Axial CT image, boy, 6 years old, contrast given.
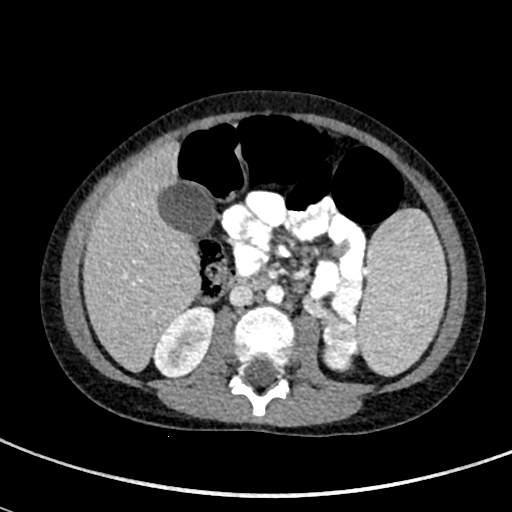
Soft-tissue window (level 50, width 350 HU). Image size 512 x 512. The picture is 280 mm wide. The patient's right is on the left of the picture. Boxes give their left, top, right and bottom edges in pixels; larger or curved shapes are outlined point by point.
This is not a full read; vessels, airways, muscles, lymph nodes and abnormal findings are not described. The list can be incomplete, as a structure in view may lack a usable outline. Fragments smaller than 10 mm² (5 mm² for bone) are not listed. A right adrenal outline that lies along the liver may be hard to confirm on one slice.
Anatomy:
Liver: outline (171, 141) (177, 142) (176, 176) (157, 190) (153, 208) (167, 229) (182, 236) (193, 247) (196, 290) (187, 307) (162, 332) (147, 364) (134, 372) (110, 355) (94, 329) (84, 296) (84, 257) (92, 224) (106, 195) (139, 161); 48.9 cm²
Gallbladder: outline (173, 182) (192, 184) (201, 189) (210, 199) (215, 211) (215, 219) (210, 228) (204, 233) (197, 236) (181, 234) (168, 227) (158, 216) (155, 206) (156, 196) (164, 186); 7.6 cm²
Spleen: outline (404, 208) (422, 210) (433, 227) (446, 268) (446, 296) (435, 333) (422, 354) (403, 371) (385, 376) (373, 370) (362, 355) (358, 318) (368, 275) (370, 240) (384, 221); 34.0 cm²
Duodenum: outline (230, 268) (233, 268) (236, 273) (243, 278) (252, 278) (257, 273) (264, 271) (272, 278) (274, 282) (273, 284) (259, 290) (255, 290) (242, 284) (229, 288) (227, 286) (228, 273); 1.9 cm²
Small intestine: outline (326, 161) (332, 171) (329, 180) (331, 201) (342, 216) (361, 227) (365, 239) (359, 269) (363, 286) (356, 306) (357, 354) (343, 346) (326, 343) (322, 322) (301, 305) (314, 276) (316, 262) (332, 243) (325, 233) (313, 241) (300, 241) (277, 224) (272, 232) (267, 266) (248, 277) (238, 273) (230, 237) (221, 226) (226, 209) (242, 201) (247, 192) (265, 190) (287, 195); 36.4 cm²
Large intestine: outline (259, 113) (297, 116) (330, 131) (335, 138) (335, 146) (323, 161) (294, 184) (262, 187) (248, 183) (227, 202) (216, 201) (198, 185) (178, 179) (179, 143) (192, 130) (213, 122) (235, 123) (245, 116); left=196, top=236, right=226, bottom=304; outline (357, 146) (366, 146) (379, 153) (393, 166) (403, 182) (399, 204) (384, 220) (375, 225) (363, 225) (346, 216) (335, 204) (331, 193) (332, 177) (340, 159) (347, 151); 47.9 cm²
Right kidney: outline (198, 306) (207, 307) (213, 311) (213, 328) (207, 349) (199, 363) (190, 372) (179, 377) (168, 377) (160, 371) (154, 361) (156, 346) (166, 329) (180, 315) (188, 309); 8.9 cm²
Left kidney: left=322, top=345, right=352, bottom=371; 1.8 cm²
Bones: outline (235, 377) (249, 387) (258, 396) (265, 395) (281, 381) (284, 381) (287, 384) (287, 391) (283, 397) (272, 398) (265, 405) (263, 414) (257, 415) (254, 413) (252, 403) (247, 396) (233, 392) (231, 382); left=236, top=308, right=292, bottom=362
Skin surface: outline (237, 90) (306, 92) (356, 108) (386, 125) (417, 149) (459, 200) (475, 233) (483, 261) (486, 290) (483, 328) (475, 355) (462, 379) (439, 404) (423, 415) (390, 429) (337, 437) (300, 437) (257, 431) (174, 431) (136, 423) (102, 408) (69, 379) (58, 363) (42, 322) (39, 285) (46, 244) (68, 198) (102, 158) (148, 122) (198, 98)